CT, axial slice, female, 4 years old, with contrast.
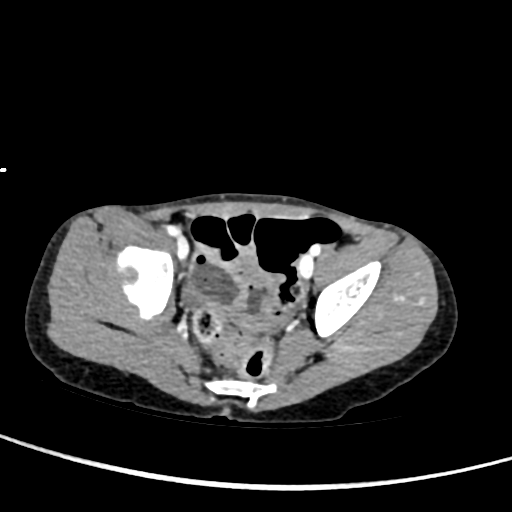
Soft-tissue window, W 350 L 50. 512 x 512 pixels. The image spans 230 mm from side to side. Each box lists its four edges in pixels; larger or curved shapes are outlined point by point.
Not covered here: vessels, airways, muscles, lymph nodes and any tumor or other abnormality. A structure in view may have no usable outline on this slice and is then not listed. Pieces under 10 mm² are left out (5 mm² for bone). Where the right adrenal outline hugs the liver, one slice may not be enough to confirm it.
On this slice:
| Structure | Location |
|---|---|
| Small intestine | outline (247, 211) (256, 215) (251, 229) (254, 261) (270, 280) (261, 309) (270, 327) (263, 333) (247, 327) (233, 327) (220, 307) (204, 303) (202, 297) (186, 285) (193, 257) (189, 228) (192, 219) (199, 214) (225, 216) |
| Large intestine | left=168, top=210, right=185, bottom=224; outline (201, 306) (210, 306) (217, 308) (221, 311) (227, 318) (231, 329) (231, 331) (221, 338) (209, 351) (201, 344) (193, 330) (193, 314) (196, 309); outline (318, 214) (334, 218) (342, 226) (343, 235) (335, 243) (313, 243) (300, 257) (297, 269) (305, 296) (284, 323) (273, 323) (264, 313) (272, 277) (256, 260) (254, 225) (261, 216) (299, 219) |
| Rectum | outline (239, 329) (246, 329) (256, 335) (261, 335) (269, 340) (272, 345) (273, 357) (271, 366) (266, 375) (260, 379) (254, 380) (241, 377) (229, 368) (216, 362) (212, 357) (213, 350) (226, 337) |
| Gonad (ovary) | left=182, top=289, right=201, bottom=306 |
| Bones | outline (129, 246) (165, 252) (171, 258) (173, 275) (166, 304) (159, 313) (148, 319) (140, 316) (140, 309) (128, 299) (124, 291) (124, 286) (132, 285) (139, 275) (132, 266) (127, 265) (120, 268) (118, 264) (120, 253); outline (223, 380) (251, 382) (253, 384) (261, 386) (274, 384) (276, 387) (275, 391) (260, 395) (256, 399) (255, 404) (252, 407) (250, 407) (248, 405) (250, 398) (248, 396) (228, 393) (216, 393) (206, 385) (209, 382); outline (375, 261) (379, 262) (380, 269) (375, 285) (366, 300) (334, 332) (327, 336) (321, 336) (315, 324) (315, 310) (322, 291) (334, 282) |
| Skin surface | outline (211, 194) (286, 196) (331, 212) (388, 223) (410, 233) (439, 259) (453, 288) (456, 324) (446, 350) (429, 367) (384, 397) (339, 418) (318, 423) (244, 423) (171, 415) (88, 393) (50, 373) (30, 349) (25, 331) (25, 312) (36, 270) (57, 229) (75, 214) (97, 206) (151, 204) |